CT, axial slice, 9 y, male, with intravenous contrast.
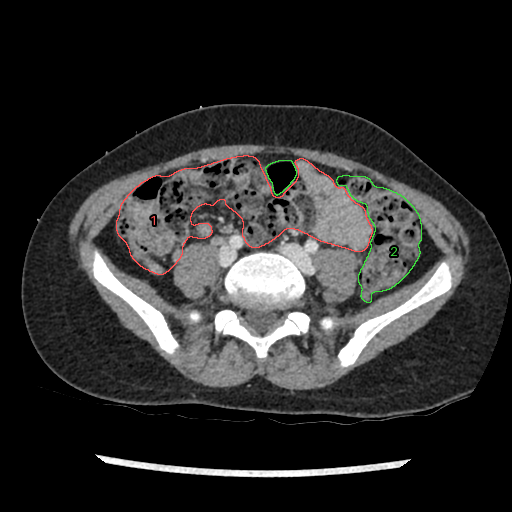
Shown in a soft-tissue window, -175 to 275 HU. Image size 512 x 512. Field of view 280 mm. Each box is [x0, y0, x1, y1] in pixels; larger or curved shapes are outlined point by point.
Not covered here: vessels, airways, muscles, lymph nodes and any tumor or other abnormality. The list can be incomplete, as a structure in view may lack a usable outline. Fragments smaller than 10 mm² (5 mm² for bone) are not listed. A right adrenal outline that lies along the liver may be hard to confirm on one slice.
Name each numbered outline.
1: small bowel
2: large bowel
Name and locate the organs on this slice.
- Small bowel: outline 243,155 253,156 259,161 276,197 296,180 298,169 294,162 299,158 328,175 337,187 343,187 350,198 364,208 372,228 367,247 354,251 320,241 293,228 285,229 264,245 251,247 242,236 242,219 220,199 213,205 202,204 192,212 191,223 208,223 212,232 205,238 188,237 180,258 168,271 157,274 140,266 116,230 120,205 127,195 152,176 168,176 184,168 196,168
- Large bowel: outline 278,160 291,160 295,167 296,175 290,184 282,192 276,195 273,191 272,183 268,178 265,167 268,164; outline 342,175 365,176 375,186 400,194 414,207 420,218 421,240 417,260 394,286 373,292 370,302 360,296 362,289 358,274 370,250 375,227 368,216 366,205 354,199 345,185 337,184 337,177
- Bone: outline 96,254 99,255 114,277 122,285 162,315 172,337 177,343 172,352 170,353 160,346 148,325 123,298 96,279 94,276 94,257; [192, 314, 197, 319]; outline 223,310 230,310 233,312 239,323 252,336 259,338 269,335 280,327 293,312 300,312 306,315 309,322 307,329 304,332 289,334 277,339 269,346 266,354 263,357 260,357 257,355 253,347 243,339 217,329 215,318 216,315; outline 258,253 276,254 290,260 303,280 304,288 302,293 295,297 281,296 275,299 269,294 250,293 241,288 235,292 230,292 225,284 225,278 229,271 243,258; [323, 320, 331, 327]; outline 443,263 446,264 449,270 451,277 450,287 440,295 407,311 385,325 369,340 352,363 343,365 340,361 339,353 353,337 356,330 368,320 394,310 405,303 428,282
- Body surface (skin): outline 219,104 311,105 342,110 364,118 404,144 483,214 510,264 510,298 487,363 469,393 442,407 383,420 281,415 192,404 129,406 78,391 47,366 28,334 21,294 26,251 42,213 75,175 127,139 172,116